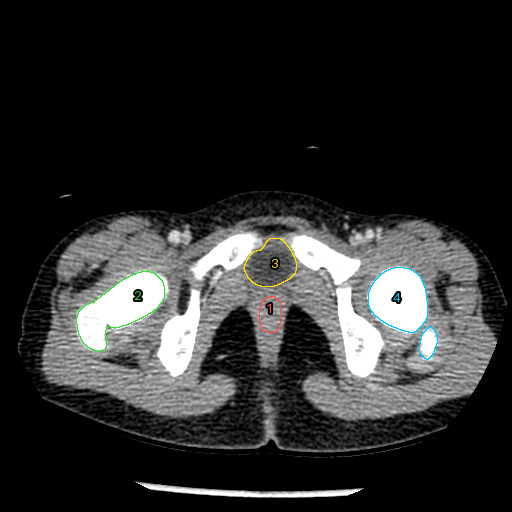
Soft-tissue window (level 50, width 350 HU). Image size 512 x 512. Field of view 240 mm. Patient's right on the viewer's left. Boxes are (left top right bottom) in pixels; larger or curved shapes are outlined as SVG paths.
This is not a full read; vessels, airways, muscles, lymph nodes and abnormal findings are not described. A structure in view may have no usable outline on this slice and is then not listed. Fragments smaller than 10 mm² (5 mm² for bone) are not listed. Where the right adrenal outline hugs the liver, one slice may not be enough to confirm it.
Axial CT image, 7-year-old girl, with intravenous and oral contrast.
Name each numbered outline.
1: rectum
2: right proximal femur
3: urinary bladder
4: left proximal femur
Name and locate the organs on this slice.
Urinary bladder: (243 238 296 286)
Rectum: (259 296 280 332)
Right proximal femur: outline M147 270L155 273L163 282L165 289L162 302L152 312L131 323L115 328L107 327L105 349L97 351L87 347L78 334L76 324L78 311L122 279Z
Left proximal femur: outline M394 267L413 270L420 276L425 287L427 317L414 332L388 325L375 316L368 305V291L374 280L384 271Z; (419 326 437 359)
Other bones: outline M192 290L198 292L200 312L192 354L186 368L180 374L173 376L157 355L161 345L162 330L169 320L175 316H182L187 311Z; outline M237 234H250L256 239V241L253 243V247L244 260L231 269H226L219 263L215 264L208 269L199 279L197 278L192 268L195 267L198 262L218 244Z; outline M303 235L317 240L346 257L359 260L360 263L358 268L344 281L336 284L331 273L325 267L321 266L314 270L301 262L296 256L292 248V242L296 236Z; outline M346 287L350 288V302L353 311L371 324L379 332L383 341L373 370L366 376L352 373L346 362L342 330L338 316V296L336 293L338 288Z
Skin surface: outline M256 190L302 193L363 213L408 214L427 218L461 232L481 249L502 288L505 310L483 372L464 403L442 428L405 443L348 453H299L276 448L198 449L118 431L67 411L42 394L22 357L19 327L38 270L63 237L85 222L107 214L131 210L190 211L234 194Z